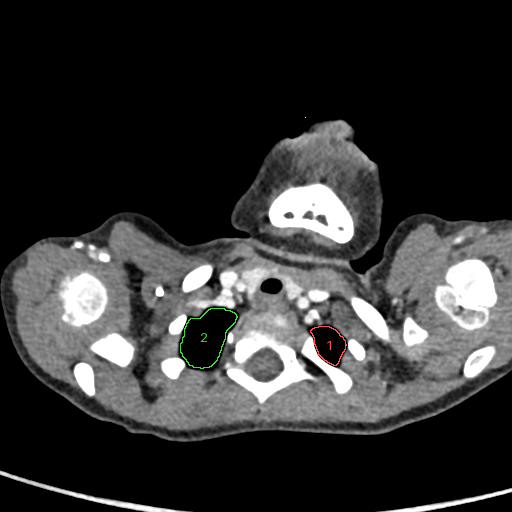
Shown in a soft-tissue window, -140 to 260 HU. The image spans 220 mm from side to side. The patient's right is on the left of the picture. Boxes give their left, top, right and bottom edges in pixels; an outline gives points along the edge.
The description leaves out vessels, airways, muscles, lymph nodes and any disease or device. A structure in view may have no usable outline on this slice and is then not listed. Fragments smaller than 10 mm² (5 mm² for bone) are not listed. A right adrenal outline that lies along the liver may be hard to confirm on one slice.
Pediatric CT, axial slice, boy aged 5, with contrast.
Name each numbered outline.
1: left lung
2: right lung
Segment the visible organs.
Right lung: left=180, top=308, right=237, bottom=368
Vertebral canal: left=249, top=352, right=280, bottom=380
Esophagus: left=264, top=297, right=284, bottom=312
Left lung: left=310, top=326, right=346, bottom=365
Bone: left=60, top=273, right=107, bottom=326; left=74, top=362, right=94, bottom=395; left=91, top=333, right=133, bottom=366; left=161, top=357, right=184, bottom=379; left=169, top=314, right=186, bottom=334; left=182, top=265, right=211, bottom=291; outline (253, 330) (267, 334) (277, 342) (291, 348) (295, 353) (298, 363) (311, 377) (292, 382) (260, 402) (251, 391) (228, 375) (228, 368) (226, 366) (229, 364) (231, 368) (239, 368) (259, 382) (269, 382) (284, 370) (284, 363) (280, 355) (268, 345) (259, 348) (241, 363) (235, 359) (236, 344); outline (313, 184) (321, 184) (330, 189) (347, 210) (353, 225) (353, 233) (347, 241) (340, 243) (304, 227) (278, 227) (271, 222) (269, 210) (275, 199) (290, 188); outline (309, 337) (312, 339) (313, 347) (316, 354) (325, 363) (341, 370) (348, 375) (351, 380) (351, 386) (347, 391) (343, 393) (338, 393) (330, 377) (316, 363) (302, 352) (304, 343); left=348, top=339, right=365, bottom=360; outline (354, 297) (363, 300) (379, 313) (385, 322) (385, 325) (388, 330) (387, 339) (384, 339) (376, 334) (357, 314) (352, 305) (352, 298); left=403, top=318, right=427, bottom=345; outline (470, 259) (481, 261) (489, 270) (496, 300) (493, 305) (487, 308) (487, 320) (482, 326) (466, 329) (440, 308) (435, 294) (438, 286) (450, 285) (446, 280) (448, 270); outline (488, 346) (493, 347) (494, 349) (494, 353) (491, 359) (475, 375) (470, 377) (466, 376) (464, 373) (464, 366) (469, 356) (475, 351)
Body surface (skin): outline (319, 126) (340, 128) (363, 146) (377, 170) (384, 209) (392, 220) (418, 214) (462, 220) (510, 218) (510, 375) (441, 413) (386, 433) (340, 435) (260, 431) (180, 442) (135, 433) (93, 417) (53, 391) (28, 369) (1, 323) (0, 272) (3, 265) (38, 241) (78, 234) (123, 213) (146, 216) (183, 240) (215, 238) (230, 225) (238, 199) (269, 152) (286, 137)